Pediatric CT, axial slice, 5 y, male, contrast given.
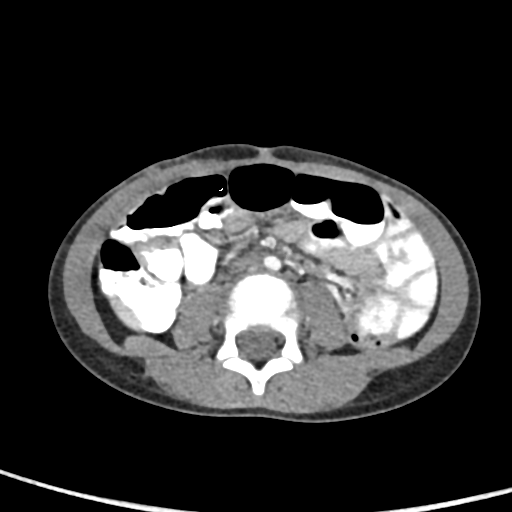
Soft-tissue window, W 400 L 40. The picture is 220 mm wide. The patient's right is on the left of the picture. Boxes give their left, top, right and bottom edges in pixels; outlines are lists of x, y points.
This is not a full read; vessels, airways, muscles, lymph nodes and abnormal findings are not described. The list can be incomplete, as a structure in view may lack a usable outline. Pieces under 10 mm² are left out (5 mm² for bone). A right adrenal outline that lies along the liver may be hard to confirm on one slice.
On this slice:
Large bowel at outline (106, 239) (140, 247) (171, 245) (179, 249) (183, 264) (181, 303) (174, 321) (165, 331) (145, 331) (142, 322) (121, 299) (105, 294) (100, 289) (96, 260) (98, 249); outline (352, 326) (360, 334) (368, 338) (388, 337) (391, 338) (392, 341) (389, 346) (384, 348) (361, 349) (352, 344) (347, 338) (348, 330); area 12.1 cm². Small bowel: outline (252, 161) (275, 162) (317, 174) (365, 182) (382, 191) (420, 233) (435, 263) (437, 295) (423, 327) (399, 342) (395, 342) (391, 335) (363, 333) (351, 315) (340, 311) (322, 283) (324, 280) (335, 282) (345, 303) (351, 305) (358, 298) (359, 281) (270, 235) (264, 231) (262, 223) (229, 237) (212, 230) (203, 231) (202, 236) (222, 247) (224, 252) (212, 279) (189, 291) (183, 289) (185, 259) (179, 245) (140, 245) (109, 235) (123, 213) (156, 188) (183, 176); area 52.8 cm². Liver: left=110, top=299, right=141, bottom=332. Bone: outline (265, 275) (282, 280) (291, 292) (289, 307) (283, 313) (297, 324) (295, 339) (301, 360) (293, 361) (291, 369) (270, 376) (264, 384) (263, 392) (256, 394) (250, 380) (243, 374) (224, 367) (217, 355) (226, 339) (226, 320) (233, 313) (230, 302) (234, 289) (248, 276) with a hole (256, 323) (269, 324) (286, 337) (282, 356) (270, 360) (259, 371) (237, 356) (234, 343) (234, 336) (240, 330). Body surface (skin) at outline (226, 144) (296, 147) (342, 158) (408, 186) (449, 220) (473, 260) (479, 281) (480, 307) (472, 343) (459, 366) (446, 380) (405, 405) (348, 420) (297, 422) (263, 417) (218, 417) (175, 411) (132, 397) (96, 377) (73, 356) (55, 327) (48, 297) (52, 263) (68, 231) (97, 199) (136, 172) (163, 160).